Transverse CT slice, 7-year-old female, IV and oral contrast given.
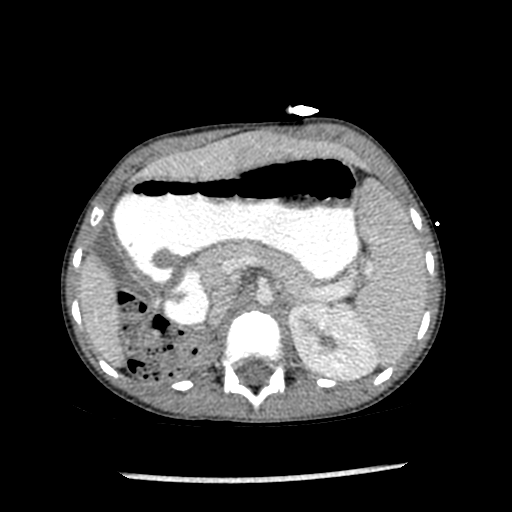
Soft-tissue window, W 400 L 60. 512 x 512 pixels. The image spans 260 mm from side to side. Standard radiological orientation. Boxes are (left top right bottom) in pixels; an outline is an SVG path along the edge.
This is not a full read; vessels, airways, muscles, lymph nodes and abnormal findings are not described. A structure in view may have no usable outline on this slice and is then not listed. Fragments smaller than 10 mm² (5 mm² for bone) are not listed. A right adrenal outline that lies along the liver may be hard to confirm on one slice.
Structures:
[{"structure": "spinal canal", "location": ["(238 359 270 383)"]},
{"structure": "liver", "location": ["outline M88 255H92L100 263L114 288L115 331L122 358V364L119 367L111 364L101 355L92 343L84 325L79 286L82 267Z", "outline M248 131L339 142L358 156L373 173L334 155H298L259 163L227 176H146L126 183L134 174L156 160Z"], "area": "about 22.1 cm² on this slice"},
{"structure": "gallbladder", "location": ["outline M106 221L123 261L134 277L151 294L150 297H141L120 288L112 280L101 261L90 251L89 245L94 235Z"], "area": "about 4.3 cm² on this slice"},
{"structure": "spleen", "location": ["outline M368 177L381 183L404 211L421 247L425 270L426 301L419 324L405 350L384 368L380 366L378 349L355 303L358 292L371 284L377 275L376 260L358 225L360 193Z"], "area": "about 22.8 cm² on this slice"},
{"structure": "stomach", "location": ["outline M298 157L339 158L350 164L357 175L355 218L361 249L356 260L335 277L313 281L281 252L249 240L213 245L184 258L164 253L159 259L173 264L175 273L170 282L160 288L139 276L127 263L109 217L116 198L133 182L145 178L191 180L232 177L262 164Z"], "area": "about 57.2 cm² on this slice"},
{"structure": "pancreas", "location": ["outline M233 243L253 244L283 256L304 279L314 283L313 294L305 300L296 298L255 256L242 255L224 259L220 263L223 273L234 289L219 300L212 302L194 261L205 250Z"], "area": "about 8.1 cm² on this slice"},
{"structure": "duodenum", "location": ["(162 265 208 324)"], "area": "about 5.1 cm² on this slice"},
{"structure": "large intestine", "location": ["outline M117 288L155 302L161 315L175 324H202L208 327L217 340V354L212 363L199 373L172 381L148 382L135 377L128 370L122 352L115 312Z"], "area": "about 16.1 cm² on this slice"},
{"structure": "left kidney", "location": ["outline M314 303H341L359 318L377 351V363L372 372L357 379L341 380L323 377L303 365L292 342L288 314L294 306Z"], "area": "about 14.0 cm² on this slice"},
{"structure": "skeleton", "location": ["(71 301 81 323)", "(73 248 82 267)", "(90 207 103 225)", "(99 360 118 377)", "(172 380 192 390)", "outline M253 310L268 314L276 322L280 336L278 356L271 359L267 355L252 353L241 357L230 365L237 376L238 383L254 396H257L269 384L271 376L278 367L282 369L284 383L283 391L278 390L268 394L257 406L240 393L224 390L226 367L223 361L227 358L225 352L228 332L232 322L238 316Z", "(317 378 335 387)", "(374 367 392 384)", "(410 208 421 229)", "(417 312 429 339)", "(425 251 433 273)"]},
{"structure": "outer skin contour", "location": ["outline M302 109L349 122L368 133L398 164L425 206L435 228L445 274L441 322L426 356L407 380L381 401L361 411L323 421L255 425L173 419L145 411L116 395L81 360L66 329L62 312L64 254L85 205L118 161L146 140L198 126L272 121Z"]}]